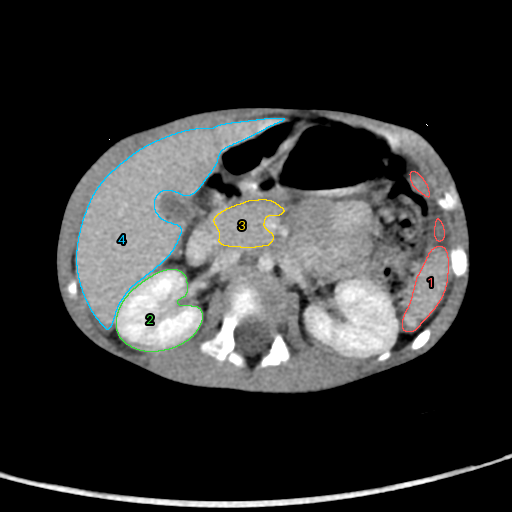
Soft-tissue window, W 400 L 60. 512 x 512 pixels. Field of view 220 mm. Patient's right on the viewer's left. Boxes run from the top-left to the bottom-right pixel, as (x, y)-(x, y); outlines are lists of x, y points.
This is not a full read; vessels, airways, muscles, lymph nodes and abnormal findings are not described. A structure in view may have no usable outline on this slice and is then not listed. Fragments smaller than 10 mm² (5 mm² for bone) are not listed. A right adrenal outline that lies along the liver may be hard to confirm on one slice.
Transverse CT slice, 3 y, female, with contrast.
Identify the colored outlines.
1: spleen
2: right kidney
3: pancreas
4: liver
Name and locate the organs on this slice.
[{"structure": "spinal canal", "location": ["outline (248, 321) (261, 322) (267, 327) (269, 331) (269, 342) (267, 346) (260, 351) (245, 351) (238, 345) (236, 341) (235, 335) (237, 329) (240, 325)"]},
{"structure": "liver", "location": ["outline (264, 118) (284, 119) (223, 149) (215, 166) (194, 193) (182, 195) (163, 190) (156, 196) (155, 211) (162, 219) (180, 226) (181, 233) (170, 254) (125, 294) (111, 326) (106, 329) (84, 297) (76, 265) (80, 227) (97, 187) (120, 163) (156, 140) (184, 130)"]},
{"structure": "gallbladder", "location": ["outline (162, 192) (171, 192) (176, 194) (186, 202) (190, 209) (189, 217) (184, 221) (173, 221) (164, 218) (156, 208) (156, 198)"]},
{"structure": "spleen", "location": ["outline (436, 246) (444, 247) (447, 252) (448, 273) (445, 290) (435, 308) (420, 325) (413, 331) (405, 331) (402, 328) (402, 319) (411, 299) (416, 277) (428, 253)", "(409, 171)-(429, 197)", "(434, 218)-(444, 241)"]},
{"structure": "stomach", "location": ["outline (313, 122) (342, 126) (380, 143) (388, 154) (380, 176) (368, 186) (342, 195) (253, 194) (251, 184) (271, 172) (280, 163) (296, 133)"]},
{"structure": "pancreas", "location": ["outline (258, 199) (271, 200) (284, 210) (281, 214) (269, 215) (264, 220) (264, 226) (273, 235) (272, 241) (268, 245) (255, 247) (221, 244) (218, 241) (219, 232) (214, 224) (214, 217) (226, 208) (248, 200)"]},
{"structure": "duodenum", "location": ["outline (229, 181) (244, 183) (247, 186) (249, 194) (246, 199) (232, 203) (214, 214) (211, 222) (217, 233) (215, 243) (203, 263) (197, 266) (189, 265) (185, 258) (185, 248) (190, 235) (195, 226) (212, 211) (210, 196) (213, 190)"]},
{"structure": "small intestine", "location": ["outline (307, 197) (361, 198) (371, 206) (373, 247) (370, 275) (351, 275) (333, 283) (322, 283) (274, 250) (275, 242) (291, 233) (287, 221) (288, 206)"]},
{"structure": "large intestine", "location": ["(173, 244)-(182, 259)", "(192, 197)-(208, 219)", "outline (286, 121) (296, 122) (296, 129) (281, 154) (266, 168) (258, 172) (227, 179) (212, 188) (206, 186) (206, 182) (213, 171) (221, 166) (220, 156) (224, 150)", "outline (392, 152) (405, 160) (410, 185) (429, 206) (419, 253) (421, 264) (403, 310) (372, 271) (375, 246) (372, 193) (384, 186) (382, 176)"]},
{"structure": "right kidney", "location": ["outline (166, 269) (177, 269) (185, 275) (187, 292) (177, 302) (200, 308) (201, 323) (193, 336) (175, 347) (158, 351) (131, 347) (119, 337) (116, 330) (118, 309) (133, 288) (153, 274)"]},
{"structure": "left kidney", "location": ["outline (351, 277) (368, 278) (379, 283) (387, 292) (395, 312) (397, 334) (394, 343) (385, 351) (368, 357) (346, 357) (330, 350) (307, 332) (304, 323) (304, 311) (312, 304) (322, 307) (333, 318) (338, 318) (341, 312) (335, 301) (335, 289) (341, 281)"]},
{"structure": "skeleton", "location": ["outline (243, 288) (250, 290) (254, 294) (252, 299) (255, 304) (255, 308) (251, 312) (245, 313) (241, 316) (237, 320) (237, 323) (233, 329) (234, 346) (232, 352) (239, 356) (242, 361) (240, 365) (236, 365) (229, 360) (229, 353) (223, 360) (219, 360) (214, 355) (204, 351) (202, 349) (202, 345) (206, 342) (212, 341) (221, 331) (224, 318) (228, 314) (230, 315) (233, 310) (235, 295) (240, 293)", "(262, 336)-(288, 366)", "(412, 330)-(429, 349)", "(439, 193)-(455, 208)", "(451, 249)-(466, 275)"]},
{"structure": "outer skin contour", "location": ["outline (242, 107) (337, 112) (382, 120) (413, 130) (437, 151) (455, 181) (465, 210) (470, 270) (465, 295) (454, 320) (429, 349) (400, 365) (338, 387) (298, 394) (263, 394) (196, 388) (159, 378) (110, 355) (79, 330) (60, 294) (56, 258) (64, 211) (80, 178) (104, 151) (134, 132) (190, 114)"]}]